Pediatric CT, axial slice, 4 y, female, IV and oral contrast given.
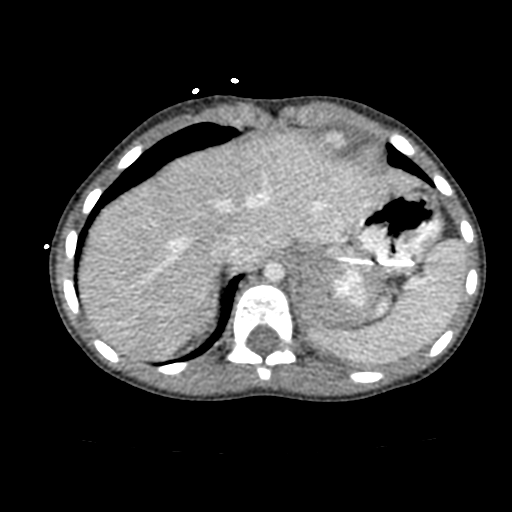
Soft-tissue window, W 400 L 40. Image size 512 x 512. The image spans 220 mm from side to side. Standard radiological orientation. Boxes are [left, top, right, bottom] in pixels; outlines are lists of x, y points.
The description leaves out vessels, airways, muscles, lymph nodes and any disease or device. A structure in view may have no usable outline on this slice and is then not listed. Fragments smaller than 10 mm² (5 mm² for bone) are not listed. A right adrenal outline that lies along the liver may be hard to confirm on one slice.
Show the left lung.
Outline 387,144 392,145 414,161 425,172 430,182 426,182 400,169 391,166 387,161 385,153 385,147; 1.3 cm².
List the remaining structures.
- Liver: outline 288,129 308,132 321,145 368,172 383,174 399,170 425,187 398,191 382,198 359,217 343,241 299,242 277,247 255,268 231,275 221,265 205,291 187,338 163,357 133,357 103,339 82,307 78,288 80,260 98,215 188,155; 71.1 cm²
- Right lung: outline 196,124 214,124 233,129 234,133 228,139 219,143 206,145 172,157 150,175 104,203 93,216 95,207 102,195 145,152 165,138; outline 234,279 236,279 236,283 234,285 233,294 231,298 231,305 227,316 218,329 214,339 206,347 201,348 208,343 221,324 222,311 224,308 224,297 228,287; 5.9 cm²
- Right adrenal gland: outline 216,278 218,284 218,295 213,318 208,327 202,333 197,334 196,328 203,304 212,283; 1.2 cm²
- Spinal canal: [247, 327, 278, 354]
- Spleen: outline 452,238 464,245 466,269 463,292 447,324 423,346 388,363 363,365 332,355 309,335 312,328 359,329 385,318 413,286 429,252 443,240; 15.0 cm²
- Heart: outline 324,127 351,130 375,140 380,144 385,155 386,168 383,171 373,171 346,158 318,137 318,131; 3.3 cm²
- Stomach: outline 411,191 424,192 437,199 443,220 441,233 410,272 386,281 368,310 356,315 336,311 329,305 324,291 321,251 326,246 348,241 361,219 374,207 393,196; 16.7 cm²
- Bones: [63, 279, 78, 313]; [65, 231, 76, 258]; [83, 189, 100, 212]; [94, 340, 118, 362]; [118, 146, 140, 168]; [159, 363, 185, 374]; outline 259,285 272,286 285,297 291,321 291,336 289,341 286,341 266,322 259,322 250,330 244,344 249,350 257,354 261,361 259,363 234,362 228,356 236,345 234,319 237,305 247,290; [258, 368, 270, 379]; [266, 349, 295, 365]; [351, 372, 381, 382]; [391, 135, 414, 154]; [430, 331, 452, 355]; [434, 175, 451, 195]; [460, 220, 473, 242]; [466, 270, 476, 294]
- Skin surface: outline 224,94 256,98 321,95 359,102 407,127 453,177 479,225 485,252 485,282 479,307 467,333 436,370 408,385 354,400 308,401 254,396 198,401 167,397 130,385 99,367 76,343 56,307 49,273 51,243 70,199 94,169 150,117 187,100